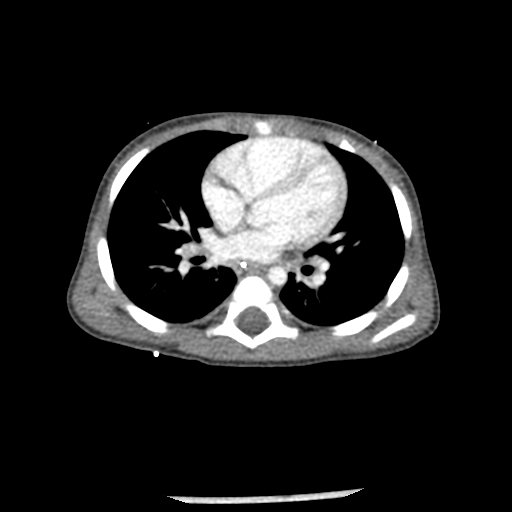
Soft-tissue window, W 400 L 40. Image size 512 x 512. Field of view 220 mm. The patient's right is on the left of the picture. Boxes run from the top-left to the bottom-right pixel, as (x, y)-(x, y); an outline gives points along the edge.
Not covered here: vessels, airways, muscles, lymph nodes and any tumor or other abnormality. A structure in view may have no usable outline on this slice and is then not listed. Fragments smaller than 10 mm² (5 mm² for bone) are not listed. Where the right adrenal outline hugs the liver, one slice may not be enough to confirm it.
Axial CT, male under 2 years old, contrast-enhanced.
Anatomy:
[{"structure": "spinal canal", "location": ["(237, 306)-(267, 334)"]},
{"structure": "right lung", "location": ["outline (194, 132) (220, 132) (233, 136) (234, 140) (211, 157) (201, 175) (199, 192) (207, 221) (192, 224) (180, 208) (179, 218) (165, 224) (185, 238) (173, 251) (177, 259) (171, 269) (183, 279) (194, 271) (227, 269) (233, 274) (234, 282) (229, 292) (205, 313) (188, 319) (168, 319) (140, 306) (123, 289) (112, 264) (108, 232) (118, 195) (137, 166) (164, 144)"]},
{"structure": "left lung", "location": ["outline (335, 149) (362, 159) (387, 187) (401, 228) (403, 253) (385, 293) (370, 308) (344, 321) (315, 323) (291, 311) (280, 295) (290, 281) (316, 291) (327, 279) (331, 261) (320, 249) (338, 238) (334, 230) (344, 214) (349, 191) (347, 174) (333, 152)"]},
{"structure": "heart", "location": ["outline (266, 135) (292, 136) (322, 146) (338, 163) (346, 186) (343, 209) (329, 231) (307, 249) (277, 262) (263, 262) (228, 250) (216, 233) (201, 189) (204, 175) (218, 153) (242, 140)"]},
{"structure": "esophagus", "location": ["(234, 259)-(266, 277)"]},
{"structure": "bones", "location": ["(97, 238)-(114, 289)", "outline (143, 149) (147, 150) (146, 153) (129, 173) (111, 201) (110, 191) (118, 172) (130, 158)", "(127, 305)-(165, 332)", "outline (247, 277) (258, 278) (268, 286) (271, 293) (269, 301) (274, 304) (281, 322) (288, 328) (294, 328) (297, 331) (294, 337) (273, 337) (254, 347) (249, 347) (228, 335) (209, 333) (224, 322) (230, 303) (234, 300) (234, 292) (240, 282) with a hole (249, 305) (260, 307) (271, 321) (271, 324) (253, 339) (240, 331) (233, 322) (238, 313)", "(257, 122)-(268, 132)", "(334, 312)-(375, 335)", "(341, 142)-(354, 151)", "outline (410, 314) (414, 317) (414, 319) (409, 325) (396, 330) (377, 341) (373, 341) (374, 337) (381, 331) (401, 318)", "(387, 266)-(408, 305)", "(392, 186)-(411, 237)"]},
{"structure": "skin surface", "location": ["outline (228, 112) (291, 114) (325, 120) (364, 136) (394, 158) (407, 175) (417, 199) (439, 296) (437, 322) (424, 339) (402, 351) (367, 359) (295, 367) (226, 367) (112, 343) (92, 335) (76, 322) (68, 305) (68, 288) (96, 195) (114, 159) (133, 140) (157, 126) (180, 118)"]}]